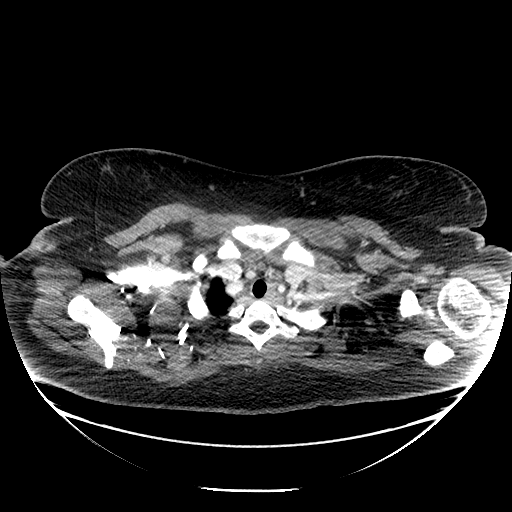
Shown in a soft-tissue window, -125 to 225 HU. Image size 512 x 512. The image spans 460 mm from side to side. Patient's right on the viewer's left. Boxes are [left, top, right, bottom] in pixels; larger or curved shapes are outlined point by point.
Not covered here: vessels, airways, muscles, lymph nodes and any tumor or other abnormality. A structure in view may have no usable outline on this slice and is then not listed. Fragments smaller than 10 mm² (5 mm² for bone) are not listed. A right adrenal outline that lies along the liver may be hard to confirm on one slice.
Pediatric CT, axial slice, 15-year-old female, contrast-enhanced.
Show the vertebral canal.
At [250, 321, 267, 333].
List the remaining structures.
- Right breast: outline 115,148 168,152 242,174 248,180 236,196 214,204 167,201 131,211 70,219 53,219 43,214 40,208 42,192 58,170 85,154; area 82.7 cm²
- Right lung: [208, 280, 231, 312]; area 4.1 cm²
- Left breast: outline 373,155 421,158 459,170 477,185 484,197 487,212 484,222 471,227 468,232 433,238 415,237 357,213 319,209 302,199 290,185 291,177 299,172; area 92.4 cm²
- Bone: outline 78,295 88,299 95,307 120,327 120,334 118,338 112,341 112,343 117,347 116,354 112,357 113,361 111,367 106,366 104,351 90,335 90,327 83,322 73,319 68,312 69,303; outline 195,286 198,289 207,308 206,314 199,319 193,315 189,303 190,297 194,293; [193, 254, 206, 272]; [208, 268, 213, 275]; [218, 240, 240, 258]; outline 255,301 265,301 269,303 268,305 275,311 278,305 287,309 295,308 298,312 316,309 324,320 324,323 315,329 309,329 277,312 277,317 284,324 291,327 293,326 298,330 292,337 285,337 279,333 273,335 259,350 244,335 233,333 229,330 233,324 240,322 247,308 with a hole 255,319 261,319 270,326 263,334 258,335 248,327; [229, 303, 244, 317]; [232, 225, 289, 251]; outline 293,241 297,242 310,253 313,257 314,262 312,266 290,259 287,260 283,257 285,250; outline 406,290 410,290 413,292 417,299 418,305 425,310 431,310 433,315 431,317 425,317 417,313 409,316 403,316 400,310 400,302 402,294; [424, 340, 454, 365]; [437, 278, 491, 339]
- Body surface (skin): outline 114,148 164,150 249,174 287,174 370,155 433,160 462,172 479,188 485,200 487,211 480,229 482,235 489,242 511,250 510,294 488,363 472,386 433,425 424,428 413,425 330,444 264,449 206,447 138,437 68,418 33,381 25,367 2,296 0,261 2,255 11,256 20,251 46,224 47,219 40,211 41,197 58,170 79,156